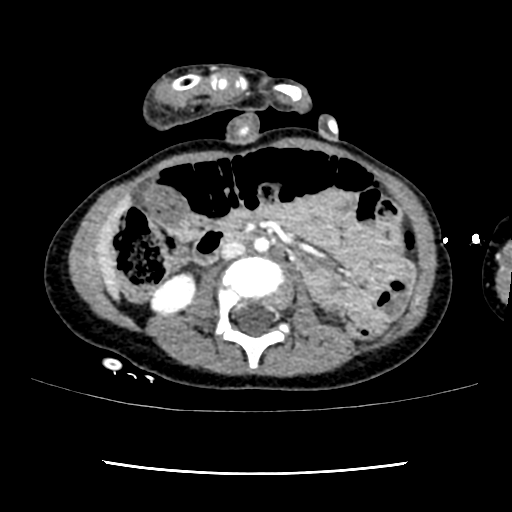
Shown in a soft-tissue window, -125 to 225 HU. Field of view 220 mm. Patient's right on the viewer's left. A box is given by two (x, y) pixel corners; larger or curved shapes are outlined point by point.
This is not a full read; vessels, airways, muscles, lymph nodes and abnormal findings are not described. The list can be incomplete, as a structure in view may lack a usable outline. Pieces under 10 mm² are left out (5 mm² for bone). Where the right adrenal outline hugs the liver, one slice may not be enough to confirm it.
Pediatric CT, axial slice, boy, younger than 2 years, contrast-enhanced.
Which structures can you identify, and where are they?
| Structure | Location |
|---|---|
| Liver | outline (124, 199) (126, 199) (127, 201) (115, 222) (109, 239) (109, 254) (118, 289) (117, 298) (114, 299) (102, 278) (96, 258) (95, 243) (96, 238) (105, 220) |
| Large intestine | outline (127, 205) (139, 207) (171, 232) (178, 241) (170, 275) (152, 292) (145, 304) (132, 302) (125, 297) (118, 285) (112, 263) (112, 234); outline (271, 145) (310, 148) (351, 158) (369, 169) (379, 185) (359, 191) (327, 187) (286, 203) (266, 204) (252, 211) (236, 207) (225, 216) (214, 219) (192, 212) (184, 196) (174, 187) (155, 183) (158, 171) (166, 166) (222, 158); outline (395, 278) (403, 278) (412, 285) (400, 315) (381, 333) (371, 339) (357, 340) (352, 337) (346, 331) (346, 323) (349, 320) (356, 320) (362, 316) (372, 306) (377, 294); (402, 222)-(416, 253) |
| Gallbladder | (128, 174)-(155, 205) |
| Small intestine | outline (155, 185) (175, 189) (192, 214) (215, 221) (224, 219) (237, 208) (250, 213) (267, 205) (294, 202) (327, 189) (359, 193) (380, 188) (401, 209) (400, 245) (414, 262) (414, 283) (397, 275) (378, 290) (370, 306) (358, 317) (328, 314) (314, 304) (294, 263) (297, 257) (293, 250) (324, 260) (330, 256) (295, 236) (278, 221) (267, 218) (251, 219) (244, 224) (246, 231) (255, 233) (249, 244) (227, 241) (221, 245) (221, 256) (216, 262) (207, 266) (190, 262) (174, 272) (180, 240) (142, 206) |
| Right kidney | (150, 272)-(196, 313) |
| Skeleton | (174, 76)-(198, 89); outline (244, 258) (271, 259) (279, 265) (282, 276) (280, 283) (271, 292) (260, 296) (240, 297) (227, 312) (230, 326) (253, 338) (285, 326) (282, 339) (267, 346) (259, 355) (255, 366) (250, 364) (246, 351) (238, 343) (226, 339) (217, 330) (220, 320) (222, 281) (230, 267); (237, 78)-(247, 89); (281, 86)-(300, 99) |
| Outer skin contour | outline (190, 64) (237, 64) (295, 82) (307, 95) (310, 110) (299, 114) (272, 107) (264, 109) (258, 113) (262, 130) (290, 126) (314, 129) (319, 119) (324, 118) (358, 152) (402, 175) (427, 199) (449, 252) (451, 293) (445, 312) (431, 336) (400, 365) (361, 383) (325, 391) (202, 389) (145, 373) (119, 353) (79, 337) (60, 318) (48, 296) (44, 268) (52, 239) (66, 217) (98, 186) (159, 150) (188, 140) (221, 138) (227, 123) (235, 115) (230, 109) (218, 111) (161, 132) (146, 124) (142, 117) (143, 95) (167, 72); (482, 228)-(510, 305) |